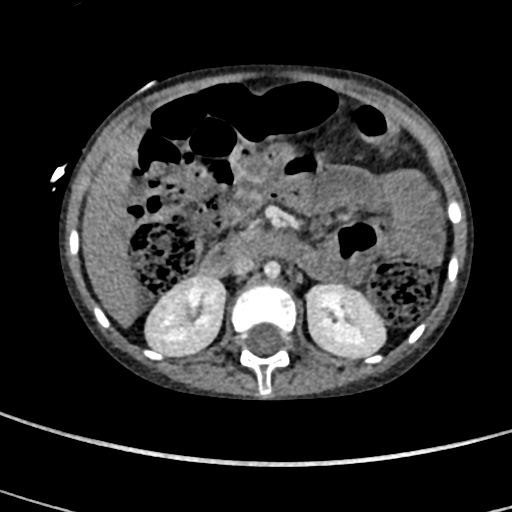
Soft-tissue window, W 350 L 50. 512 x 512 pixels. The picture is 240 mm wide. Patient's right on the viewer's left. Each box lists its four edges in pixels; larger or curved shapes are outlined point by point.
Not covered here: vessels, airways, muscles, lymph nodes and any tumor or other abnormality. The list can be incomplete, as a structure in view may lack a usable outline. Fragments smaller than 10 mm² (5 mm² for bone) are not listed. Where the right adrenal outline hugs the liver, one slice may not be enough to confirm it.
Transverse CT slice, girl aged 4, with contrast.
Structures:
- Vertebral canal: left=247, top=323, right=281, bottom=356
- Liver: outline (132, 127) (139, 128) (141, 132) (126, 177) (122, 255) (131, 283) (136, 316) (132, 323) (121, 326) (102, 303) (88, 276) (82, 224) (86, 200) (100, 166) (117, 138); area 14.7 cm²
- Pancreas: left=240, top=223, right=261, bottom=241
- Duodenum: outline (266, 229) (284, 232) (315, 248) (321, 256) (322, 265) (319, 275) (310, 275) (293, 261) (278, 255) (260, 257) (240, 255) (231, 263) (227, 274) (223, 277) (199, 273) (204, 258) (217, 245) (227, 241) (247, 244); area 6.6 cm²
- Small bowel: outline (275, 142) (314, 142) (321, 148) (324, 160) (333, 165) (356, 165) (372, 173) (397, 168) (413, 168) (424, 173) (439, 193) (445, 213) (445, 250) (441, 264) (437, 266) (411, 255) (381, 254) (359, 284) (322, 281) (324, 262) (318, 243) (352, 220) (377, 215) (357, 208) (308, 215) (270, 201) (247, 219) (233, 225) (228, 206) (240, 182) (234, 164) (238, 148) (253, 145) (261, 150); area 38.2 cm²
- Large bowel: outline (299, 80) (313, 80) (339, 94) (340, 105) (334, 118) (294, 137) (241, 142) (232, 155) (236, 185) (226, 200) (229, 224) (189, 276) (175, 283) (147, 310) (140, 312) (125, 257) (124, 224) (130, 168) (152, 110) (166, 100) (221, 82) (243, 82) (252, 90) (261, 92) (279, 83); left=350, top=103, right=399, bottom=157; outline (396, 257) (422, 260) (431, 264) (437, 271) (436, 293) (430, 308) (418, 321) (404, 327) (387, 324) (364, 293) (364, 286) (372, 270) (381, 261); area 64.4 cm²
- Right kidney: outline (197, 276) (215, 278) (224, 287) (225, 301) (216, 335) (207, 345) (188, 355) (169, 356) (153, 350) (144, 332) (148, 316) (169, 291) (185, 280); area 10.7 cm²
- Left kidney: outline (326, 284) (344, 284) (353, 288) (374, 309) (384, 328) (385, 341) (371, 355) (362, 358) (337, 355) (321, 347) (310, 336) (305, 295) (314, 286); area 10.2 cm²
- Bone: left=70, top=231, right=77, bottom=253; left=95, top=308, right=108, bottom=326; left=145, top=351, right=161, bottom=359; left=232, top=286, right=295, bottom=331; outline (244, 350) (247, 350) (253, 355) (263, 359) (271, 357) (280, 351) (284, 351) (287, 354) (289, 360) (288, 363) (284, 366) (277, 365) (270, 371) (269, 382) (272, 388) (268, 393) (261, 393) (257, 372) (252, 367) (244, 365) (240, 361) (242, 352); left=369, top=356, right=379, bottom=361; left=409, top=325, right=423, bottom=342; left=448, top=203, right=460, bottom=222; left=449, top=258, right=457, bottom=280
- Body surface (skin): outline (248, 63) (333, 67) (377, 78) (403, 93) (426, 114) (457, 162) (473, 220) (472, 261) (463, 297) (434, 346) (403, 374) (379, 387) (339, 397) (291, 401) (223, 399) (167, 389) (140, 377) (114, 359) (90, 332) (68, 292) (58, 246) (60, 207) (66, 178) (93, 132) (119, 104) (151, 82) (196, 69)